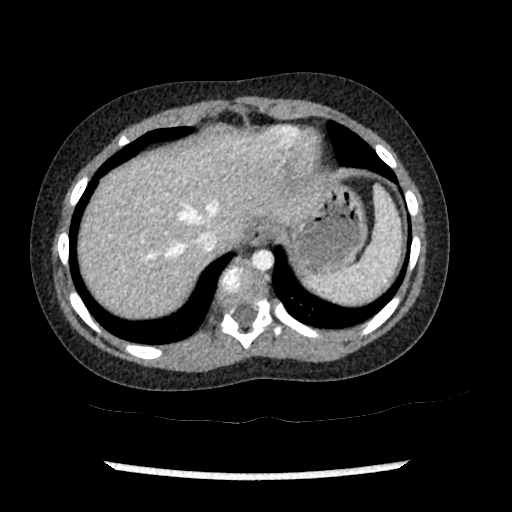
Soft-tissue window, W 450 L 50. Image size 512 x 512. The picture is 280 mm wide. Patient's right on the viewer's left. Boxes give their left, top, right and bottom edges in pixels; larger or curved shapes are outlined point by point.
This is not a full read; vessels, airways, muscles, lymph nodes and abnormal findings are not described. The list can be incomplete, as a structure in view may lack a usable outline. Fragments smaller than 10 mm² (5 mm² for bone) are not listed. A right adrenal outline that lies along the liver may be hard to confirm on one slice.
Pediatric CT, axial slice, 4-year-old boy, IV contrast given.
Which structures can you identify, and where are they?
| Structure | Location |
|---|---|
| Right lung | outline (162, 128) (186, 128) (188, 131) (177, 137) (151, 141) (109, 169) (97, 180) (83, 208) (75, 236) (75, 260) (85, 289) (96, 304) (115, 318) (125, 322) (161, 320) (184, 306) (196, 289) (202, 273) (213, 262) (227, 254) (230, 258) (217, 276) (213, 296) (203, 320) (192, 333) (166, 343) (142, 343) (124, 339) (109, 331) (84, 302) (74, 284) (70, 267) (70, 226) (76, 206) (98, 169) (125, 146) (148, 132) |
| Liver | outline (215, 123) (253, 129) (245, 141) (244, 155) (253, 166) (269, 176) (291, 182) (324, 170) (331, 175) (333, 182) (292, 227) (265, 216) (252, 218) (245, 227) (242, 242) (209, 261) (196, 276) (184, 301) (172, 312) (158, 317) (129, 318) (110, 311) (90, 291) (78, 256) (80, 225) (95, 188) (106, 174) (132, 158) (191, 136) |
| Vertebral canal | left=233, top=303, right=256, bottom=325 |
| Heart | outline (276, 124) (307, 125) (321, 134) (324, 155) (318, 170) (298, 179) (283, 179) (262, 170) (248, 158) (245, 149) (249, 138) (255, 132) |
| Esophagus | left=246, top=226, right=268, bottom=246 |
| Left lung | outline (277, 249) (281, 251) (295, 281) (310, 296) (338, 308) (351, 310) (364, 308) (381, 298) (397, 281) (398, 284) (390, 299) (383, 306) (352, 325) (321, 327) (305, 323) (297, 319) (286, 308) (274, 290) (272, 277); outline (330, 121) (340, 124) (356, 134) (377, 155) (378, 158) (389, 167) (394, 175) (394, 179) (392, 180) (367, 167) (358, 165) (343, 165) (336, 156) (334, 146) (328, 132) (327, 125) |
| Stomach | outline (340, 182) (350, 188) (363, 205) (366, 220) (364, 241) (358, 252) (340, 267) (321, 272) (304, 271) (292, 256) (289, 236) (310, 206) (330, 187) |
| Spleen | outline (375, 183) (388, 192) (399, 215) (402, 230) (401, 258) (393, 279) (380, 295) (359, 305) (341, 304) (316, 293) (301, 279) (343, 270) (361, 258) (372, 238) (375, 225) (372, 187) |
| Bone | left=57, top=233, right=68, bottom=263; left=70, top=178, right=87, bottom=204; outline (73, 293) (75, 293) (79, 297) (87, 310) (91, 320) (97, 326) (99, 331) (91, 327) (74, 309) (70, 301) (70, 295); left=119, top=136, right=128, bottom=145; left=126, top=345, right=161, bottom=359; outline (264, 299) (269, 304) (268, 313) (271, 318) (271, 321) (245, 348) (232, 335) (225, 333) (222, 330) (221, 323) (223, 321) (224, 316) (228, 314) (238, 325) (237, 331) (239, 333) (247, 334) (251, 332) (254, 329) (252, 324) (258, 313) (259, 306) (256, 303); left=222, top=267, right=239, bottom=291; left=274, top=327, right=280, bottom=334; outline (279, 304) (281, 304) (284, 310) (292, 318) (313, 330) (317, 335) (315, 337) (310, 337) (301, 334) (280, 320) (275, 313) (276, 306); outline (395, 298) (398, 299) (398, 302) (391, 314) (375, 329) (368, 333) (363, 333) (362, 332) (368, 323) (389, 302); left=376, top=145, right=396, bottom=167; left=405, top=191, right=418, bottom=215; left=410, top=237, right=420, bottom=268 |
| Body surface (skin) | outline (288, 72) (330, 74) (370, 88) (404, 118) (427, 153) (445, 201) (449, 255) (441, 297) (425, 331) (408, 350) (390, 363) (362, 375) (330, 381) (256, 379) (207, 389) (158, 391) (122, 385) (86, 368) (64, 347) (46, 319) (30, 265) (30, 233) (36, 200) (46, 172) (63, 142) (98, 108) (135, 90) (170, 82) (240, 80) |